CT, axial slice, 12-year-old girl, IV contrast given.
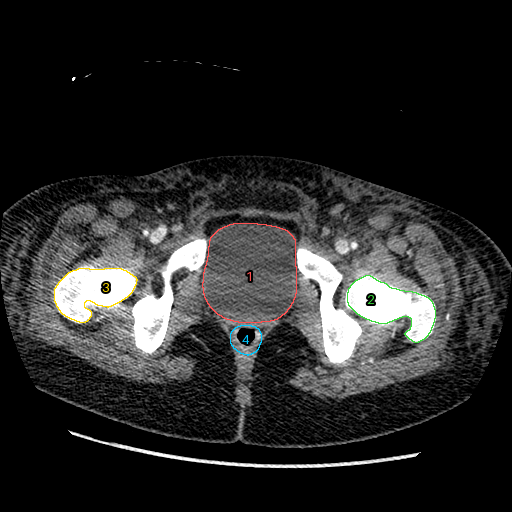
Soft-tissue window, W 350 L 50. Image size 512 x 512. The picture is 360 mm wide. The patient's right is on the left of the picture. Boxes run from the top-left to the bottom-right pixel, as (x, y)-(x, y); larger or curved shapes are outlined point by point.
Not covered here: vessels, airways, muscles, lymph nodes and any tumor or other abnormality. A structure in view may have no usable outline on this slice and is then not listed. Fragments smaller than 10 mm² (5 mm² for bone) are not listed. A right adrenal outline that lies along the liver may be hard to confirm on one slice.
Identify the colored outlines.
1: urinary bladder
2: left femoral head
3: right femoral head
4: rectum
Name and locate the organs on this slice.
[{"structure": "right femoral head", "location": ["outline (78, 268) (121, 268) (135, 276) (137, 280) (132, 292) (111, 306) (97, 305) (87, 300) (84, 306) (91, 311) (91, 316) (87, 321) (79, 322) (62, 314) (54, 301) (54, 288) (58, 282) (68, 272)"]},
{"structure": "urinary bladder", "location": ["outline (233, 223) (276, 226) (287, 230) (295, 239) (296, 293) (290, 307) (277, 319) (261, 322) (226, 319) (217, 314) (204, 297) (202, 282) (210, 237) (218, 229)"]},
{"structure": "rectum", "location": ["outline (240, 325) (255, 326) (259, 329) (261, 333) (261, 342) (258, 349) (255, 352) (248, 355) (237, 351) (233, 348) (230, 343) (231, 331) (235, 327)"]},
{"structure": "left femoral head", "location": ["outline (365, 275) (370, 275) (392, 288) (424, 295) (432, 301) (435, 318) (430, 332) (424, 339) (414, 342) (404, 334) (411, 325) (411, 319) (407, 316) (387, 323) (378, 323) (360, 316) (348, 305) (348, 288) (355, 280)"]},
{"structure": "other bones", "location": ["(85, 301)-(91, 305)", "outline (197, 239) (205, 241) (204, 260) (197, 269) (191, 270) (183, 265) (170, 272) (167, 283) (172, 292) (173, 301) (166, 333) (158, 347) (150, 353) (146, 352) (135, 344) (135, 337) (132, 335) (134, 333) (132, 309) (137, 302) (147, 295) (159, 299) (164, 294) (167, 282) (163, 273) (167, 269) (170, 258) (176, 250)", "outline (302, 248) (326, 259) (341, 275) (332, 296) (332, 305) (336, 310) (343, 310) (361, 328) (352, 353) (341, 362) (332, 362) (325, 352) (319, 305) (322, 290) (318, 281) (313, 278) (305, 278) (298, 267) (297, 252)"]},
{"structure": "outer skin contour", "location": ["outline (238, 154) (314, 162) (420, 198) (462, 216) (498, 246) (511, 263) (510, 295) (491, 354) (465, 400) (429, 421) (383, 437) (331, 447) (290, 448) (200, 443) (164, 437) (85, 411) (48, 395) (38, 387) (20, 354) (1, 295) (1, 218) (7, 209) (33, 190) (69, 178) (100, 174) (133, 176) (189, 160)"]}]